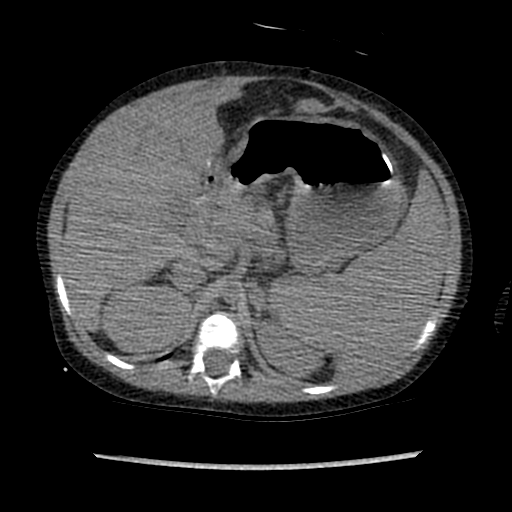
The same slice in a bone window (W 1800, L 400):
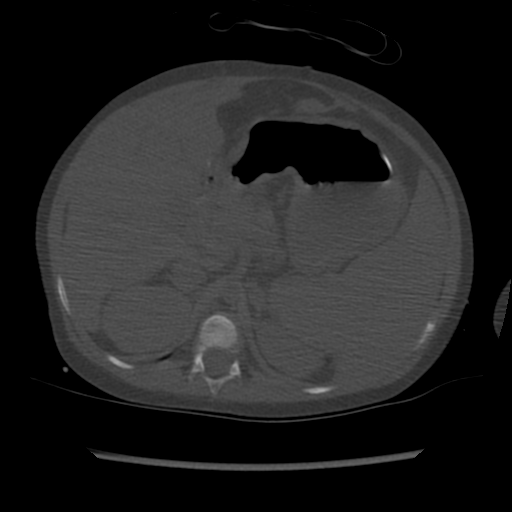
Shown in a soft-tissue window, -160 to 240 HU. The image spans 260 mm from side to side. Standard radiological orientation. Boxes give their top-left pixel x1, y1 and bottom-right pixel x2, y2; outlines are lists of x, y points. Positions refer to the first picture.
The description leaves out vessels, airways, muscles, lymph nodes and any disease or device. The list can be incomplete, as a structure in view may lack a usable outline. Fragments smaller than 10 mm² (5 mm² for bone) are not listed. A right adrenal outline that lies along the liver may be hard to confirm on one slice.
CT, axial slice, 2-year-old girl.
Outlined structures:
- Liver: outline [248, 78, 250, 81, 239, 88, 237, 97, 217, 108, 224, 132, 218, 170, 220, 179, 194, 199, 181, 224, 185, 244, 216, 268, 210, 270, 197, 261, 179, 260, 143, 281, 113, 288, 101, 304, 98, 330, 95, 333, 91, 331, 78, 318, 70, 302, 62, 265, 68, 203, 66, 189, 85, 146, 109, 118, 148, 96, 187, 84]
- Right kidney: outline [133, 286, 174, 288, 188, 300, 191, 304, 189, 322, 185, 333, 178, 340, 162, 349, 151, 351, 125, 351, 111, 340, 102, 326, 106, 303, 113, 291]
- Duodenum: outline [222, 182, 227, 188, 246, 192, 249, 195, 244, 208, 248, 225, 228, 259, 218, 262, 205, 256, 186, 239, 184, 223, 196, 201]
- Vertebral canal: x1=203 y1=348 x2=229 y2=373
- Stomach: outline [272, 114, 321, 115, 358, 122, 383, 144, 398, 169, 406, 197, 406, 208, 400, 221, 385, 238, 345, 260, 334, 270, 302, 272, 292, 267, 284, 222, 285, 208, 294, 188, 291, 174, 274, 176, 256, 192, 230, 187, 222, 177, 223, 162, 247, 123, 258, 116]
- Pancreas: x1=247 y1=194 x2=275 y2=232
- Left adrenal: x1=253 y1=294 x2=266 y2=331
- Left kidney: outline [265, 316, 269, 317, 282, 330, 294, 338, 322, 352, 325, 355, 323, 364, 308, 377, 292, 375, 272, 364, 265, 357, 257, 335, 258, 326]
- Spleen: outline [423, 168, 437, 186, 447, 219, 446, 256, 435, 303, 417, 340, 394, 367, 374, 379, 337, 385, 334, 383, 336, 356, 293, 335, 271, 316, 267, 308, 269, 286, 281, 276, 315, 277, 343, 272, 359, 257, 386, 242, 406, 218]
- Bone: x1=57 y1=277 x2=69 y2=312; x1=108 y1=355 x2=132 y2=368; outline [215, 314, 225, 316, 233, 323, 236, 332, 236, 339, 228, 347, 222, 347, 218, 345, 212, 345, 207, 347, 202, 352, 201, 360, 203, 363, 203, 370, 193, 372, 192, 368, 194, 366, 195, 356, 198, 352, 198, 346, 202, 343, 200, 340, 200, 333, 202, 330, 203, 323, 209, 317]; outline [235, 361, 238, 364, 239, 374, 234, 375, 220, 383, 218, 385, 219, 388, 215, 395, 213, 393, 213, 390, 210, 388, 210, 385, 205, 379, 207, 377, 212, 380, 219, 380, 228, 376, 230, 374, 230, 368]; x1=305 y1=387 x2=331 y2=393; x1=419 y1=322 x2=434 y2=342
- Body surface (skin): outline [229, 60, 311, 68, 368, 88, 405, 111, 425, 130, 455, 176, 471, 231, 472, 273, 468, 296, 440, 354, 412, 384, 396, 395, 349, 409, 292, 417, 158, 409, 121, 399, 94, 386, 80, 376, 60, 352, 50, 320, 36, 244, 38, 209, 54, 167, 83, 128, 120, 94, 175, 68]